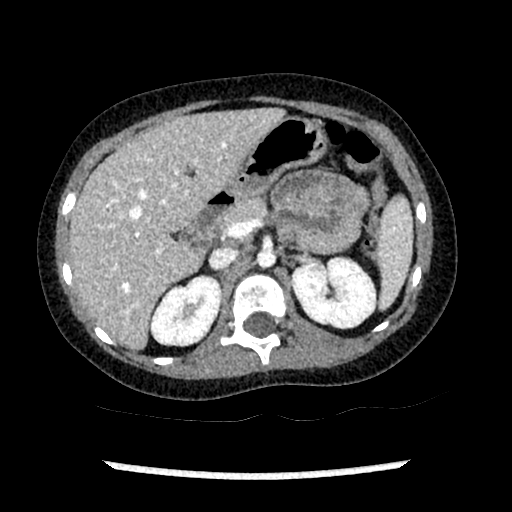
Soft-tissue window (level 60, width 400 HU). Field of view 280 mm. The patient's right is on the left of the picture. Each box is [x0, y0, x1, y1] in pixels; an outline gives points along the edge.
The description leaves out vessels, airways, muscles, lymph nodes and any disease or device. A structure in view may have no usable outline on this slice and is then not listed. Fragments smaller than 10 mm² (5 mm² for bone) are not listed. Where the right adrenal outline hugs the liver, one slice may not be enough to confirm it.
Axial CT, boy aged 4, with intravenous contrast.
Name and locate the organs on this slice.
Spinal canal: outline 256,313 268,315 272,318 275,324 273,330 265,337 255,337 248,330 248,319 253,314. Liver at outline 268,107 284,108 285,113 255,140 225,182 204,201 194,217 168,235 180,244 201,251 204,256 200,267 169,284 158,297 149,315 146,346 143,349 125,347 104,329 92,313 72,266 71,216 86,181 104,160 130,139 161,122 193,113; 75.6 cm². Spleen: outline 399,193 407,198 411,208 411,256 405,277 395,299 389,307 380,310 378,302 382,278 378,266 379,229 386,205; 9.2 cm². Stomach at outline 291,115 308,119 320,130 327,145 324,155 308,165 286,170 264,193 242,199 213,223 197,223 196,217 205,203 225,185 255,143 278,122; 15.9 cm². The pancreas is at outline 258,196 263,199 267,207 267,213 264,216 254,220 236,224 229,224 224,220 224,216 226,213 234,206 248,198; 2.5 cm². Duodenum: outline 199,225 209,225 212,227 215,233 215,240 208,249 198,247 195,245 193,241 192,233 195,228; [277, 228, 294, 244]; 2.2 cm². The small intestine is at outline 299,169 334,172 366,187 371,204 361,218 360,236 350,248 330,254 307,252 296,246 291,229 276,225 268,195 283,175; 19.7 cm². Large intestine at outline 328,119 363,131 379,146 383,153 387,200 379,219 376,263 358,251 373,204 371,186 375,173 370,171 365,174 357,174 350,170 341,152 328,143 321,130 323,123; 9.9 cm². The right kidney is at outline 204,274 214,278 221,288 219,310 209,329 200,340 189,345 159,343 152,336 150,326 153,314 162,298 170,289 181,284 184,286 196,276; 11.0 cm². Left kidney at outline 335,256 347,256 352,259 369,276 375,288 375,308 362,322 350,328 338,328 312,319 301,306 292,286 292,274 297,267 314,263 325,268 326,262; 13.8 cm². Bones: [62, 193, 75, 214]; [62, 263, 72, 284]; [95, 327, 112, 343]; [154, 357, 172, 365]; outline 255,275 267,276 276,282 282,291 285,305 285,310 281,316 273,315 264,310 255,310 242,323 243,330 254,337 261,339 270,334 277,336 279,344 270,350 268,362 265,364 262,363 257,352 252,348 238,343 223,345 220,341 222,337 230,338 235,330 235,326 230,324 234,322 233,306 237,287 246,278; [374, 322, 387, 331]; [411, 267, 421, 286]; [416, 203, 426, 222]. The skin surface is at outline 274,72 320,76 356,86 381,99 406,122 435,166 453,212 457,265 449,300 435,325 409,354 389,369 362,381 329,386 276,385 196,401 168,399 132,389 81,355 62,335 46,303 38,270 37,240 40,216 52,180 82,129 104,110 126,98 184,82.